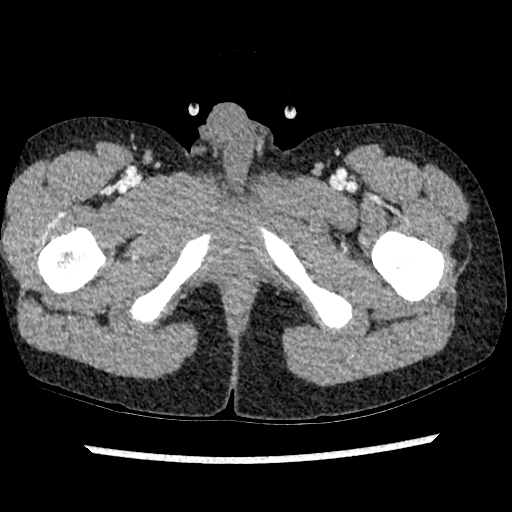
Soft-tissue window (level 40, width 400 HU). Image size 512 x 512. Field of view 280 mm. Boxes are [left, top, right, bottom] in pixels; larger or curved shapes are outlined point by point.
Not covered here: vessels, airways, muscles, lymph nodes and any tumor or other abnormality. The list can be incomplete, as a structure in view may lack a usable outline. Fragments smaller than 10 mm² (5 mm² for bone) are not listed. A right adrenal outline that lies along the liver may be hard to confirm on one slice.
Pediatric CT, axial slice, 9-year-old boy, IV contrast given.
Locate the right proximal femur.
Outline 79,229 87,229 91,233 105,256 105,260 95,274 81,286 71,291 57,291 43,279 38,266 38,257 46,244 64,234.
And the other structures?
Left proximal femur: outline 388,231 425,242 441,254 443,257 442,274 439,283 431,293 418,300 405,299 375,267 371,260 372,251 379,238
Other bones: outline 204,234 209,235 208,248 199,267 180,284 155,318 149,322 143,322 134,318 131,309 135,301 157,287 165,279 189,241; outline 262,228 288,245 315,285 340,296 351,306 351,317 345,324 336,328 330,327 322,321 314,305 303,290 275,263 268,253
Skin surface: outline 221,104 238,106 285,146 331,128 393,123 421,130 451,149 477,180 491,210 501,246 507,303 489,354 470,369 394,403 358,413 300,421 257,420 232,412 191,418 156,415 89,399 37,379 20,354 1,299 1,212 28,142 49,126 90,116 146,123 188,142 206,115